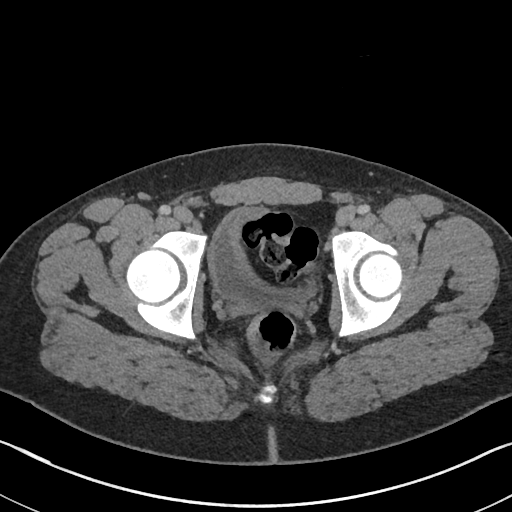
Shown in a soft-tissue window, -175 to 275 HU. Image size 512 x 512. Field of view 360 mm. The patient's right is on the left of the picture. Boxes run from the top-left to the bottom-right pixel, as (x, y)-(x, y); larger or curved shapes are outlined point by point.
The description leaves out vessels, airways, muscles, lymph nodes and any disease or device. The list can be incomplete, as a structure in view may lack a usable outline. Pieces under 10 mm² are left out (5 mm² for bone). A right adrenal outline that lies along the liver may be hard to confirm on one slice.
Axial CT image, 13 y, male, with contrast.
On this slice:
Right femoral head: outline (152, 249) (162, 250) (168, 253) (175, 260) (180, 273) (180, 280) (176, 290) (167, 299) (159, 302) (146, 302) (140, 299) (131, 291) (126, 281) (126, 271) (130, 262) (138, 254)
Urinary bladder: outline (246, 206) (269, 210) (254, 220) (245, 221) (240, 227) (241, 244) (253, 271) (264, 282) (282, 289) (312, 281) (317, 290) (313, 295) (296, 303) (273, 307) (229, 301) (216, 293) (207, 265) (208, 245) (221, 221) (235, 208)
Large intestine: outline (279, 211) (287, 211) (297, 223) (312, 225) (319, 230) (322, 238) (322, 263) (317, 277) (302, 283) (281, 286) (274, 272) (260, 260) (258, 250) (249, 249) (243, 244) (241, 231) (246, 222) (255, 222) (265, 214)
Rectum: outline (271, 310) (282, 310) (290, 316) (295, 324) (296, 339) (293, 346) (278, 361) (274, 371) (269, 374) (260, 370) (256, 365) (248, 346) (246, 329) (248, 324) (257, 315)
Left femoral head: outline (379, 253) (386, 254) (394, 258) (399, 264) (402, 272) (402, 279) (398, 288) (386, 297) (375, 297) (370, 295) (363, 289) (359, 280) (360, 268) (363, 262) (368, 257)
Other bones: outline (176, 231) (206, 237) (199, 261) (191, 306) (191, 328) (194, 335) (192, 338) (160, 330) (147, 322) (138, 311) (139, 303) (154, 306) (163, 305) (186, 287) (187, 272) (182, 261) (171, 251) (152, 246) (168, 232); (262, 385)-(275, 401); outline (353, 231) (363, 232) (391, 246) (396, 252) (390, 255) (383, 250) (375, 250) (364, 254) (353, 268) (353, 282) (357, 289) (366, 298) (375, 302) (389, 300) (398, 293) (400, 299) (390, 316) (379, 325) (340, 335) (342, 305) (334, 266) (332, 239) (344, 232)
Skin surface: outline (264, 142) (321, 148) (395, 168) (469, 202) (510, 232) (511, 398) (431, 435) (367, 455) (309, 465) (230, 467) (165, 459) (111, 445) (0, 392) (0, 257) (24, 230) (76, 196) (143, 166) (209, 148)